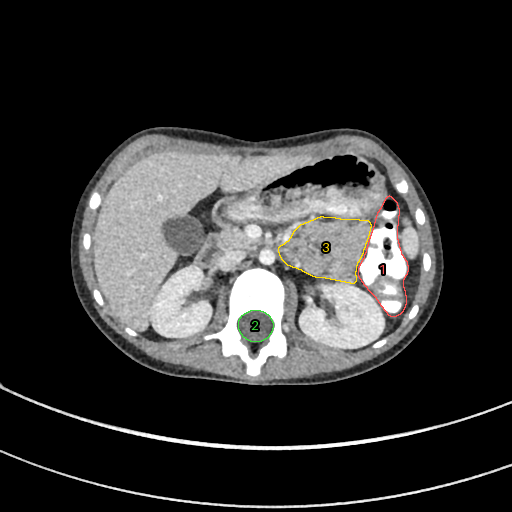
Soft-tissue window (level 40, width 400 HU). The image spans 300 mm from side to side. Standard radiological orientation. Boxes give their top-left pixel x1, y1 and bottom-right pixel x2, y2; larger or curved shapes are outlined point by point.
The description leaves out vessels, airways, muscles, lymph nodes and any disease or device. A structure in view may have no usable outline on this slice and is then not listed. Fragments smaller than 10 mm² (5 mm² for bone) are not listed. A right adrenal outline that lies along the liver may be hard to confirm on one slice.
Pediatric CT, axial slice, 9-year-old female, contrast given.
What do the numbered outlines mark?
1: large intestine
2: spinal canal
3: small intestine
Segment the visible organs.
- Spinal canal: x1=238 y1=310 x2=273 y2=341
- Liver: outline [165, 151, 313, 157, 247, 189, 224, 193, 218, 186, 186, 213, 164, 216, 158, 224, 159, 237, 177, 257, 151, 297, 147, 327, 137, 331, 114, 315, 101, 291, 93, 260, 94, 231, 103, 201, 113, 184, 141, 159]
- Gallbladder: x1=160 y1=215 x2=204 y2=255
- Spleen: x1=401 y1=216 x2=419 y2=259
- Stomach: outline [340, 152, 362, 156, 383, 178, 383, 201, 369, 215, 344, 217, 314, 213, 286, 221, 263, 222, 229, 219, 223, 214, 223, 208, 244, 192, 307, 162]
- Pancreas: outline [230, 225, 237, 226, 250, 238, 263, 238, 262, 243, 256, 247, 243, 248, 226, 242, 222, 238, 221, 231]
- Duodenum: outline [213, 231, 217, 231, 221, 239, 232, 248, 222, 252, 211, 266, 204, 268, 197, 264, 194, 261, 194, 258, 201, 248, 207, 235]
- Small intestine: outline [320, 216, 370, 222, 369, 235, 356, 266, 354, 283, 315, 277, 287, 265, 281, 259, 278, 247, 289, 239, 300, 224]
- Large intestine: outline [389, 195, 397, 202, 399, 208, 397, 238, 401, 253, 408, 265, 407, 274, 403, 280, 406, 304, 403, 311, 396, 316, 387, 314, 358, 276, 358, 267, 364, 257, 377, 212]
- Right kidney: outline [191, 264, 200, 268, 203, 282, 189, 296, 187, 303, 192, 304, 203, 299, 207, 300, 212, 309, 210, 319, 201, 330, 192, 335, 185, 337, 162, 335, 153, 328, 150, 322, 152, 302, 162, 285, 174, 273]
- Left kidney: outline [323, 282, 348, 284, 365, 291, 383, 314, 385, 324, 381, 334, 370, 343, 356, 348, 332, 347, 309, 338, 300, 328, 298, 321, 299, 315, 307, 306, 314, 305, 321, 308, 325, 312, 326, 319, 333, 318, 336, 314, 334, 306, 320, 288]
- Bones: x1=83 y1=234 x2=90 y2=249; x1=89 y1=193 x2=100 y2=208; x1=94 y1=290 x2=103 y2=304; x1=127 y1=329 x2=134 y2=335; outline [254, 268, 261, 268, 272, 273, 283, 286, 283, 313, 280, 325, 286, 345, 285, 355, 282, 357, 269, 355, 260, 366, 259, 373, 250, 375, 247, 373, 247, 364, 239, 355, 224, 355, 219, 338, 206, 339, 205, 337, 216, 334, 225, 327, 234, 283, 241, 274] with a hole [253, 309, 266, 313, 274, 321, 269, 342, 253, 360, 239, 340, 240, 335, 236, 327, 237, 319, 243, 313]; x1=373 y1=340 x2=385 y2=347; x1=396 y1=180 x2=407 y2=192; x1=409 y1=305 x2=418 y2=318; x1=415 y1=209 x2=424 y2=224; x1=423 y1=253 x2=430 y2=270
- Skin surface: outline [164, 126, 207, 130, 247, 140, 349, 128, 367, 132, 381, 140, 420, 184, 439, 229, 443, 255, 441, 288, 435, 307, 419, 333, 395, 356, 373, 369, 338, 381, 310, 385, 253, 385, 168, 375, 138, 363, 121, 351, 93, 322, 76, 292, 70, 261, 72, 223, 85, 187, 108, 155, 132, 135]